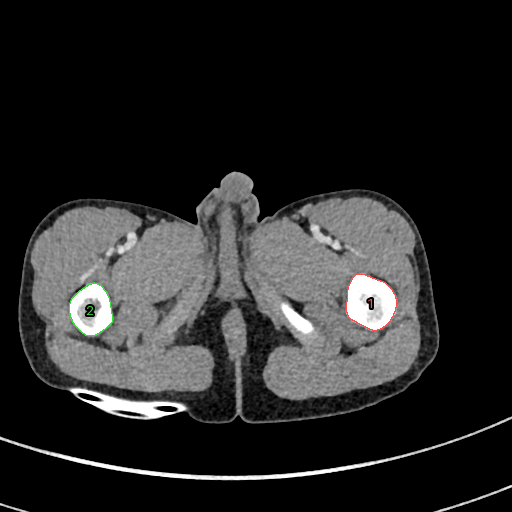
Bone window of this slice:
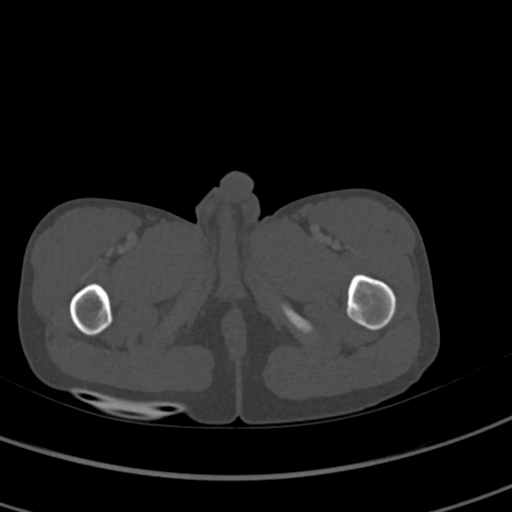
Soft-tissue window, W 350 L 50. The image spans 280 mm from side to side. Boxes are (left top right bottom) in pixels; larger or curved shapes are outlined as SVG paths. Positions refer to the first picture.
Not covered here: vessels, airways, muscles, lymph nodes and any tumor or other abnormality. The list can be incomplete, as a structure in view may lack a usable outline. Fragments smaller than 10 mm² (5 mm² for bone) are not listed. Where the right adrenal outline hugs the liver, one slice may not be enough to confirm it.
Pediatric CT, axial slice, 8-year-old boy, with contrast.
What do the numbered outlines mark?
1: upper left femur
2: upper right femur
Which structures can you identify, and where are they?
- Gonads: (203 199 216 215); (241 198 254 214)
- Upper right femur: outline M94 282L101 285L109 297L112 322L105 329L95 335H85L72 322L69 313V303L71 298L79 290Z
- Upper left femur: outline M355 274H365L383 281L395 294L396 307L393 316L380 329H369L350 319L347 315V289Z
- Remaining bones: outline M283 306H287L306 320L310 324L311 329L307 332H304L297 328L284 313Z
- Body surface (skin): outline M232 174H240L251 183L259 204L268 211L325 192L371 190L390 198L409 215L417 227L427 256L439 330L437 350L421 376L402 393L366 409L291 423H203L195 420L184 405L174 402L112 398L87 389L53 387L45 383L30 366L18 329V296L24 255L40 221L56 207L82 198L143 204L185 217L196 210L217 184Z